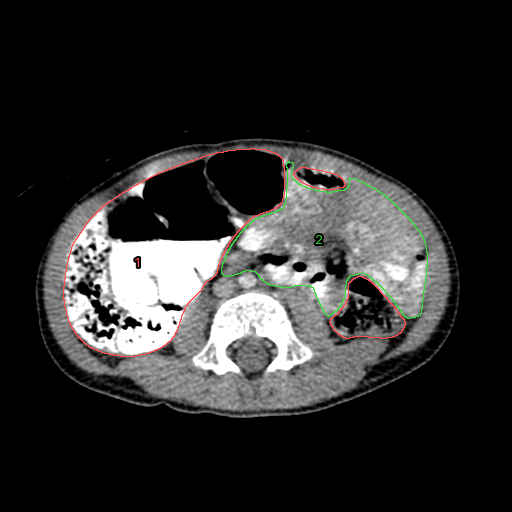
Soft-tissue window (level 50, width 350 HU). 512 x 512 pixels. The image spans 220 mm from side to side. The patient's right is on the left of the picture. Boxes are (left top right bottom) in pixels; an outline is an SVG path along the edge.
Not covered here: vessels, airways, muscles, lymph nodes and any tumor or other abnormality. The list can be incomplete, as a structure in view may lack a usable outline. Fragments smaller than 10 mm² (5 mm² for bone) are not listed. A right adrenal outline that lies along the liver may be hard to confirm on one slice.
Transverse CT slice, 2 y, male, IV and oral contrast given.
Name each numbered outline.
1: large intestine
2: small intestine
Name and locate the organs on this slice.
- Large intestine: outline M250 148L269 150L282 158V202L252 217L236 233L219 262L216 274L185 307L171 340L154 351L135 356L104 353L86 345L68 321L63 286L71 246L88 220L107 202L159 172L216 152Z; (293 167 345 189); outline M357 276H362L371 281L404 319L405 324L400 333L386 338L367 336L345 338L333 329L329 321L345 303L348 297V283Z; 57.7 cm²
- Small intestine: outline M288 161L293 163L291 176L303 186L331 192L343 190L349 184L348 179L355 178L384 194L411 220L422 235L427 252L420 315L405 317L385 291L364 273L347 279L343 301L328 316L313 288L308 285H270L250 270L228 276L221 273L228 249L246 225L283 207Z; 32.9 cm²
- Bones: outline M251 292L269 296L277 301L283 308L295 337L310 350L311 356L287 370L278 368L268 371V367L278 355L276 343L267 336L245 333L232 340L225 348L226 356L239 369L237 372L218 374L211 368L205 369L196 365L193 358L207 345L221 305Z
- Skin surface: outline M280 140L312 142L362 160L405 184L436 215L451 242L459 275L457 312L438 351L407 375L344 403L310 413L271 417H227L129 403L86 388L65 374L44 344L37 317L35 284L44 247L66 211L108 175L161 150L187 145L232 148Z